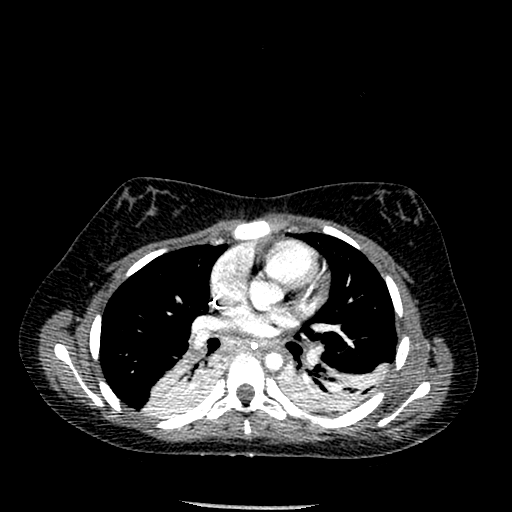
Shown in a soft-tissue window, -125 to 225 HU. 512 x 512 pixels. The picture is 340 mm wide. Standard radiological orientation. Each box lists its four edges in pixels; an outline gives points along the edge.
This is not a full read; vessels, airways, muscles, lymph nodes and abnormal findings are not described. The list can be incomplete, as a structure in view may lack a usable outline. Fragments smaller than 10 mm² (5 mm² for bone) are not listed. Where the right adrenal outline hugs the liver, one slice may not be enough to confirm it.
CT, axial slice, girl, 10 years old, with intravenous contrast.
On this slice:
[{"structure": "right breast", "location": ["outline (139, 177) (169, 179) (225, 192) (231, 195) (232, 205) (221, 219) (210, 225) (146, 243) (112, 262) (87, 283) (75, 287) (68, 285) (63, 275) (63, 264) (69, 248) (109, 197) (123, 183)"]},
{"structure": "right lung", "location": ["outline (206, 244) (225, 247) (209, 272) (207, 310) (191, 322) (184, 352) (174, 357) (175, 362) (150, 386) (145, 399) (132, 406) (114, 392) (102, 369) (100, 337) (106, 305) (129, 277) (154, 259) (182, 248)", "left=208, top=338, right=219, bottom=351"]},
{"structure": "heart", "location": ["outline (267, 236) (291, 237) (312, 246) (325, 259) (331, 281) (324, 302) (307, 319) (281, 333) (258, 336) (238, 331) (216, 315) (210, 297) (210, 277) (214, 264) (225, 251) (239, 243)"]},
{"structure": "spinal canal", "location": ["left=236, top=384, right=254, bottom=401"]},
{"structure": "esophagus", "location": ["left=245, top=338, right=263, bottom=351"]},
{"structure": "left lung", "location": ["left=288, top=342, right=301, bottom=357", "left=303, top=325, right=310, bottom=334", "outline (315, 234) (331, 236) (359, 251) (385, 284) (393, 308) (395, 331) (395, 352) (390, 361) (380, 361) (371, 370) (359, 373) (338, 369) (322, 358) (326, 345) (317, 336) (333, 332) (345, 343) (346, 349) (353, 349) (356, 339) (342, 329) (341, 323) (312, 320) (328, 301) (332, 286) (330, 263) (309, 241)"]},
{"structure": "left breast", "location": ["outline (348, 181) (400, 184) (421, 198) (439, 229) (447, 253) (447, 270) (438, 282) (431, 285) (416, 282) (373, 239) (340, 223) (296, 213) (288, 206) (289, 199) (296, 192)"]},
{"structure": "bones", "location": ["outline (57, 344) (61, 344) (65, 347) (71, 364) (81, 381) (92, 393) (95, 394) (101, 400) (101, 405) (97, 405) (89, 397) (78, 381) (74, 371) (55, 354) (54, 348)", "left=89, top=316, right=100, bottom=358", "outline (101, 383) (106, 384) (117, 398) (119, 406) (118, 410) (114, 409) (103, 396) (100, 389)", "outline (158, 250) (164, 251) (151, 259) (136, 271) (130, 274) (127, 273) (128, 270) (138, 260) (147, 254)", "outline (240, 355) (243, 357) (244, 363) (251, 364) (252, 360) (256, 360) (260, 366) (263, 373) (263, 394) (276, 401) (267, 389) (269, 382) (275, 384) (279, 391) (297, 408) (299, 411) (297, 415) (287, 413) (283, 419) (278, 419) (261, 409) (252, 409) (250, 402) (255, 393) (254, 389) (250, 384) (242, 383) (236, 388) (236, 396) (240, 402) (238, 409) (231, 407) (215, 419) (209, 419) (204, 415) (178, 428) (160, 427) (160, 423) (172, 416) (199, 406) (219, 383) (228, 379) (230, 365)", "left=234, top=221, right=269, bottom=239", "left=244, top=421, right=250, bottom=433", "outline (375, 396) (381, 396) (380, 402) (367, 415) (356, 422) (346, 426) (333, 428) (324, 427) (316, 419) (309, 417) (311, 416) (315, 418) (335, 419) (358, 407)", "outline (325, 226) (334, 228) (350, 237) (358, 245) (358, 247) (352, 245) (339, 237) (325, 232)", "outline (423, 382) (429, 383) (429, 390) (426, 394) (409, 401) (392, 419) (384, 425) (379, 425) (378, 423) (381, 420) (396, 412)", "outline (388, 277) (393, 281) (398, 290) (402, 306) (401, 314) (399, 314) (394, 307) (386, 282) (386, 278)", "left=397, top=338, right=409, bottom=366"]},
{"structure": "skin surface", "location": ["outline (144, 176) (180, 180) (245, 196) (276, 196) (342, 182) (388, 182) (414, 191) (428, 207) (440, 229) (475, 341) (477, 379) (464, 403) (450, 421) (428, 439) (404, 451) (370, 459) (137, 453) (95, 439) (64, 420) (44, 399) (22, 359) (18, 344) (22, 318) (38, 286) (104, 202) (126, 181)"]}]